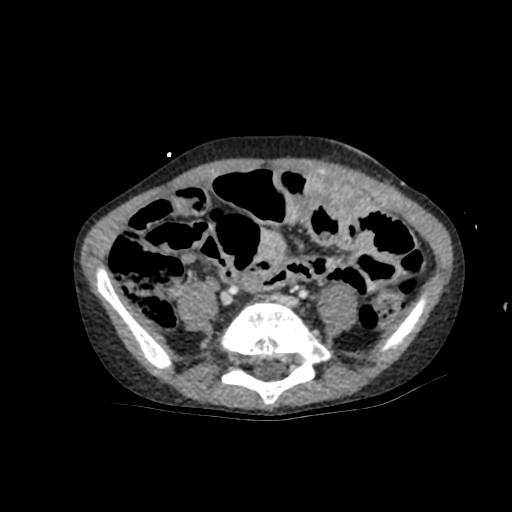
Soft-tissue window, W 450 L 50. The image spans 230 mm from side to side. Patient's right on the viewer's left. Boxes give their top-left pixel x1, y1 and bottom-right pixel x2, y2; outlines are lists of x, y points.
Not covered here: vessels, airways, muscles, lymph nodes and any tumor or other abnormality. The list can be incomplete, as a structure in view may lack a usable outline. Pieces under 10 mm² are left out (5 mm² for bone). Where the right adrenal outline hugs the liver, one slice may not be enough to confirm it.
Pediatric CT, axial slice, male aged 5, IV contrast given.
Outlined structures:
The small intestine is at outline [248, 168, 306, 172, 379, 206, 412, 230, 424, 257, 421, 269, 366, 295, 341, 282, 323, 279, 309, 282, 293, 279, 277, 289, 246, 292, 237, 285, 224, 282, 217, 267, 197, 251, 173, 252, 151, 247, 142, 234, 127, 225, 132, 214, 162, 194] with a hole [210, 193, 235, 208, 226, 212, 215, 225, 205, 216]; 49.6 cm². The large intestine is at outline [125, 228, 137, 232, 149, 248, 174, 254, 183, 263, 184, 274, 172, 297, 177, 315, 177, 324, 173, 329, 161, 329, 142, 318, 129, 305, 110, 277, 105, 261, 106, 252, 112, 238]; x1=208 y1=206 x2=223 y2=222; outline [409, 276, 415, 276, 418, 279, 418, 283, 408, 298, 405, 310, 386, 327, 375, 330, 364, 328, 358, 319, 359, 306, 363, 302, 370, 300, 382, 289, 390, 287, 400, 279]; 14.5 cm². The bones are at outline [100, 269, 103, 269, 107, 274, 113, 291, 124, 308, 165, 352, 170, 362, 169, 365, 161, 368, 157, 367, 144, 355, 139, 342, 127, 323, 98, 290, 97, 274]; outline [259, 303, 279, 304, 288, 308, 329, 352, 329, 357, 311, 365, 314, 375, 310, 380, 285, 389, 272, 403, 265, 403, 255, 390, 222, 381, 225, 374, 240, 370, 257, 380, 275, 382, 286, 378, 304, 361, 297, 352, 243, 354, 223, 345, 223, 337, 233, 321, 248, 306]; outline [422, 299, 424, 300, 422, 311, 412, 329, 395, 346, 391, 346, 384, 349, 383, 348, 387, 341]. Skin surface: outline [249, 135, 308, 135, 349, 144, 369, 154, 426, 196, 453, 225, 463, 253, 463, 288, 457, 314, 433, 359, 404, 384, 374, 397, 332, 407, 285, 415, 247, 415, 172, 406, 143, 398, 122, 385, 98, 357, 84, 327, 74, 281, 74, 250, 84, 224, 105, 204, 180, 154, 212, 140].